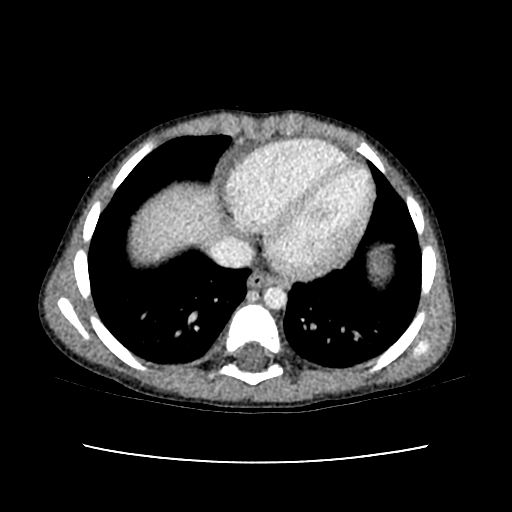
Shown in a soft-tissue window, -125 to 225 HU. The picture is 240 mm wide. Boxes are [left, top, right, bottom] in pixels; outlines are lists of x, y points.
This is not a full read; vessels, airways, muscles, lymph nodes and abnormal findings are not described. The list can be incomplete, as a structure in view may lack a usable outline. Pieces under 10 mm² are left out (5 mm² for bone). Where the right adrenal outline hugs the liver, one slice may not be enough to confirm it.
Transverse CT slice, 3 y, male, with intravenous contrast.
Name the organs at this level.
Right lung, liver, heart, spinal canal, esophagus and left lung.
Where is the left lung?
Outline 371,166 384,176 402,200 413,223 421,264 419,296 409,323 383,350 349,365 334,365 302,356 290,344 284,329 288,296 295,284 325,280 358,259 362,275 373,280 372,292 375,295 381,296 392,287 398,274 397,245 384,236 367,237 378,196 with a hole 301,317 314,321 317,329 305,331 with a hole 352,328 363,338 355,342 349,331.
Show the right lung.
Outline 215,135 228,137 229,143 209,175 171,179 146,196 128,217 123,254 128,267 140,273 148,266 164,267 190,252 197,252 222,268 248,270 245,295 210,346 198,357 170,362 146,359 123,344 98,313 88,271 92,236 101,214 119,186 146,156 175,138 with a hole 194,310 198,311 196,323 200,328 196,332 185,324.
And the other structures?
Liver: outline 177,182 210,185 222,215 247,238 227,234 207,250 198,245 189,245 157,264 137,266 128,249 132,221 151,198
Heart: outline 285,134 317,134 347,144 363,159 374,187 374,202 367,225 347,258 324,273 295,281 274,272 254,241 227,218 217,200 218,162 225,152 248,140
Spinal canal: [236, 341, 267, 371]
Esophagus: [246, 269, 275, 291]
Skeleton: outline 61,298 65,298 71,305 78,320 88,335 87,338 85,338 62,313 58,305 58,301; [74, 250, 89, 297]; [83, 202, 99, 240]; outline 92,317 97,319 144,369 139,369 131,366 112,352 96,333 92,325; outline 146,145 150,146 150,149 137,162 121,182 116,187 113,187 114,180 122,166 133,155; outline 231,364 234,365 241,372 261,373 267,371 273,365 277,365 281,368 282,372 277,376 264,379 255,384 250,384 241,379 221,372 224,366 228,366; [227, 304, 279, 352]; [357, 143, 383, 171]; outline 422,312 424,315 422,324 408,346 388,364 378,369 374,369 373,368 378,363 378,360 400,338 417,316; [407, 197, 424, 233]; [415, 342, 426, 352]; [422, 246, 436, 292]
Outer skin contour: outline 218,109 253,112 299,110 340,120 378,141 411,175 439,226 454,299 453,341 446,357 433,372 408,385 348,399 293,408 226,408 138,393 82,367 53,343 39,314 40,290 70,219 94,177 119,151 149,130 184,116